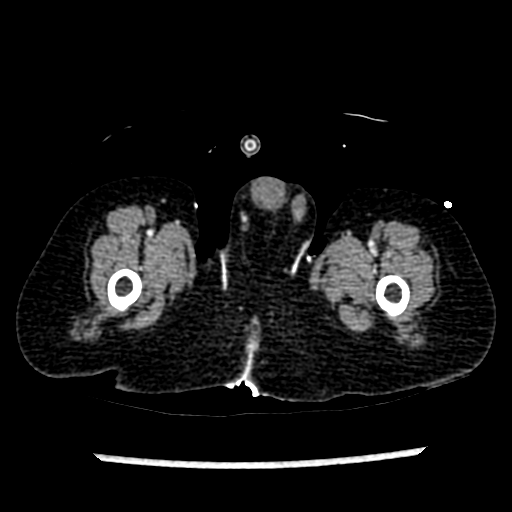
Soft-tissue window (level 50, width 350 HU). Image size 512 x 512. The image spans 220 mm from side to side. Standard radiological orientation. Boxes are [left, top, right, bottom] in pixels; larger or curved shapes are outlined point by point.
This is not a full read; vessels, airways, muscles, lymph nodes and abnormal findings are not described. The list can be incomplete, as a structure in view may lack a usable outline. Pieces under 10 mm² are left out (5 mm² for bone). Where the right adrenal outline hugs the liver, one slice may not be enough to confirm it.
Pediatric CT, axial slice, 2-year-old boy, contrast-enhanced.
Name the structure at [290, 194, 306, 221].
Gonad.
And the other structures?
Bone: outline 122,270 129,270 133,272 139,279 140,288 138,295 133,301 124,307 117,307 110,301 108,287 111,278; outline 388,276 395,276 399,278 407,287 407,301 404,308 398,313 391,313 382,307 377,298 378,284 381,280
Body surface (skin): outline 134,176 161,176 184,184 195,199 201,237 208,245 215,244 224,234 237,193 257,178 276,178 295,184 323,210 332,208 348,194 363,188 393,188 427,197 454,216 485,274 495,306 495,328 489,349 472,372 450,383 383,396 354,396 312,404 278,401 234,388 137,394 124,390 105,377 55,378 45,375 29,363 18,342 16,309 23,285 55,227 77,200 100,185